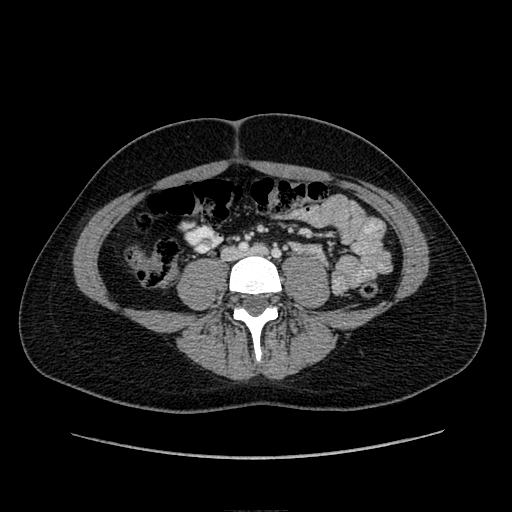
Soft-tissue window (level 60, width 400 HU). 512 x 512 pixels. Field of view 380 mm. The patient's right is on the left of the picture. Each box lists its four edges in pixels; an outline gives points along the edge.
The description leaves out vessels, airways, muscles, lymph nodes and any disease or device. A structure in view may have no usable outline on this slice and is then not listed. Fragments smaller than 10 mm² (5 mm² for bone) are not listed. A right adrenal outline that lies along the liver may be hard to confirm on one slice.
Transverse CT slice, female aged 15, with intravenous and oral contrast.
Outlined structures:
Small intestine: outline (182, 220) (196, 220) (220, 235) (222, 240) (213, 248) (202, 253) (196, 253) (186, 241) (178, 226) (179, 222); outline (332, 194) (345, 194) (356, 201) (368, 216) (385, 223) (382, 243) (390, 252) (392, 263) (391, 273) (363, 281) (349, 289) (342, 297) (337, 297) (332, 292) (331, 273) (337, 267) (340, 256) (353, 252) (339, 240) (337, 230) (328, 224) (317, 228) (302, 220) (274, 217) (306, 206) (319, 205); outline (291, 242) (297, 242) (302, 244) (319, 244) (323, 250) (327, 267) (315, 255) (297, 253) (292, 250) (289, 246); 34.9 cm²
Large intestine: outline (210, 177) (242, 181) (315, 179) (326, 186) (327, 194) (295, 209) (252, 214) (232, 219) (218, 228) (193, 217) (178, 219) (175, 227) (184, 242) (184, 250) (179, 258) (181, 273) (177, 281) (165, 287) (143, 287) (125, 264) (123, 253) (131, 240) (142, 237) (133, 222) (138, 213) (147, 210) (147, 197) (160, 188); outline (369, 281) (374, 281) (377, 284) (378, 292) (375, 297) (371, 299) (366, 299) (360, 293) (359, 289) (363, 284); 55.2 cm²
Bones: outline (249, 256) (262, 257) (275, 266) (277, 275) (280, 279) (281, 289) (275, 292) (260, 292) (255, 294) (234, 291) (229, 288) (232, 268) (240, 260); outline (242, 308) (251, 316) (254, 317) (260, 315) (266, 308) (275, 308) (277, 311) (277, 316) (274, 319) (265, 322) (261, 328) (259, 336) (261, 355) (259, 360) (256, 358) (255, 355) (253, 338) (250, 329) (243, 320) (235, 319) (233, 316) (234, 310)
Skin surface: outline (272, 113) (322, 120) (366, 139) (406, 173) (443, 217) (467, 253) (485, 301) (483, 339) (467, 366) (410, 399) (350, 413) (249, 405) (205, 413) (168, 415) (114, 405) (42, 375) (29, 361) (20, 339) (18, 317) (22, 294) (42, 248) (98, 169) (129, 142) (168, 124) (196, 118) (232, 120)